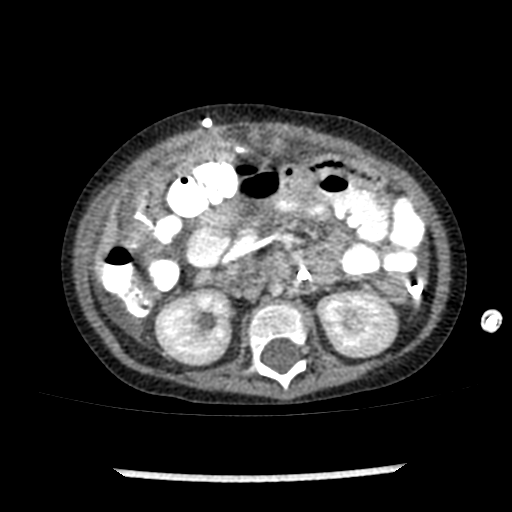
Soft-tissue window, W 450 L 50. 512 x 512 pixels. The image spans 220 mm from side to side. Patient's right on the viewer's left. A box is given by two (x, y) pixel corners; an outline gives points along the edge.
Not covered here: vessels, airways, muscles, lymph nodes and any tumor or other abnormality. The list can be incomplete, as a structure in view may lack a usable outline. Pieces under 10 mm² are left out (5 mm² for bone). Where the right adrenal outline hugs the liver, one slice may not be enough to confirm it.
CT, axial slice, girl, younger than 2 years, IV and oral contrast given.
Structures:
- Spinal canal: (261, 338)-(298, 372)
- Liver: outline (123, 189) (125, 189) (126, 191) (122, 195) (119, 203) (115, 240) (100, 262) (96, 263) (96, 258) (100, 249) (108, 215) (120, 192)
- Stomach: (246, 133)-(291, 158)
- Small intestine: outline (325, 153) (342, 154) (366, 162) (386, 176) (386, 190) (391, 195) (409, 198) (427, 233) (429, 266) (424, 277) (413, 283) (394, 283) (353, 273) (328, 285) (308, 287) (293, 286) (276, 277) (267, 282) (253, 283) (238, 296) (224, 293) (214, 286) (193, 287) (198, 270) (187, 263) (185, 248) (197, 222) (193, 217) (179, 215) (168, 206) (166, 196) (174, 179) (188, 168) (206, 162) (228, 164) (239, 179) (245, 179) (270, 166)
- Large intestine: outline (210, 133) (223, 133) (242, 140) (264, 156) (265, 162) (256, 173) (239, 176) (228, 162) (199, 161) (181, 170) (168, 182) (162, 205) (167, 212) (181, 218) (182, 228) (164, 248) (164, 254) (179, 262) (179, 277) (145, 317) (136, 317) (121, 297) (109, 291) (96, 275) (98, 266) (116, 242) (122, 198) (140, 174) (155, 161) (178, 146); outline (370, 280) (378, 280) (395, 286) (405, 286) (408, 291) (406, 301) (402, 304) (397, 304) (393, 301) (389, 301) (381, 295) (361, 290) (361, 286) (365, 282)
- Right kidney: outline (203, 288) (215, 288) (228, 299) (235, 312) (229, 319) (231, 334) (223, 354) (215, 361) (207, 365) (188, 365) (175, 359) (159, 344) (155, 334) (155, 320) (173, 300)
- Left kidney: outline (347, 291) (379, 296) (386, 300) (394, 311) (397, 332) (391, 344) (381, 353) (371, 357) (352, 357) (339, 354) (333, 347) (318, 318) (316, 307) (324, 297)
- Skeleton: outline (282, 305) (292, 308) (300, 314) (300, 321) (305, 336) (303, 343) (298, 344) (286, 336) (273, 337) (261, 350) (259, 361) (275, 372) (285, 374) (297, 362) (304, 360) (305, 368) (293, 376) (286, 388) (276, 379) (262, 375) (256, 369) (251, 369) (254, 365) (254, 353) (250, 343) (252, 321) (260, 310) (268, 306)
- Outer skin contour: outline (242, 104) (318, 117) (334, 116) (364, 126) (405, 153) (443, 195) (457, 222) (465, 251) (463, 300) (449, 334) (431, 356) (410, 373) (376, 387) (298, 403) (205, 401) (133, 385) (107, 367) (82, 336) (66, 300) (61, 262) (66, 229) (86, 185) (116, 151) (147, 128) (198, 107)